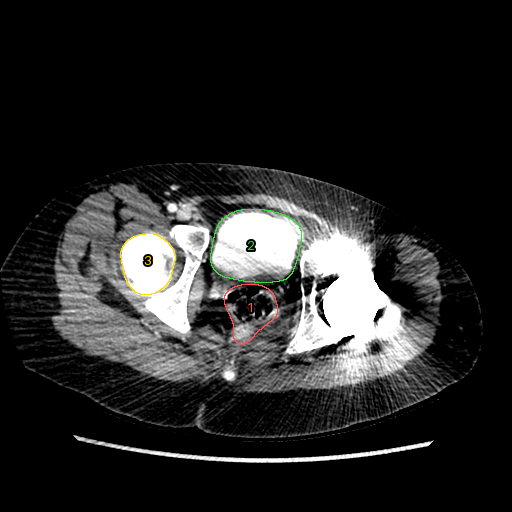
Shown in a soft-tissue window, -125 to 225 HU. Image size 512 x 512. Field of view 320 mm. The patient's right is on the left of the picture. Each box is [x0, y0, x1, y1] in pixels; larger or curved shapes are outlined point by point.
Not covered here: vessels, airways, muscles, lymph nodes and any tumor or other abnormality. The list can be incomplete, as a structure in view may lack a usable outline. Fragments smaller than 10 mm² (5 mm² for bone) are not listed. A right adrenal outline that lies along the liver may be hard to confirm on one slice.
Pediatric CT, axial slice, 10 y, female, with intravenous and oral contrast.
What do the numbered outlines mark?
1: rectum
2: urinary bladder
3: right femoral head
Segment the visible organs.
[{"structure": "urinary bladder", "location": ["outline 241,209 278,212 299,225 299,252 293,271 286,279 272,282 243,281 224,277 213,269 210,253 216,227 226,215"]},
{"structure": "rectum", "location": ["[223, 284, 277, 344]"]},
{"structure": "right femoral head", "location": ["outline 145,233 153,233 163,238 172,247 175,255 169,281 163,288 151,294 137,293 129,286 124,277 120,257 121,248 128,239"]},
{"structure": "other bones", "location": ["outline 188,256 193,262 197,260 199,265 193,275 189,287 186,304 186,316 189,328 183,333 174,329 154,313 146,309 145,302 152,294 159,291 165,291 179,279", "[170, 225, 209, 259]", "[225, 372, 233, 379]", "outline 310,246 316,251 332,254 335,259 351,261 358,258 371,267 377,286 386,296 373,318 374,337 371,340 366,339 357,345 353,343 358,338 349,335 310,350 287,351 293,347 290,343 300,322 302,309 307,324 313,318 309,296 314,285 317,314 329,325 323,314 323,295 339,275 336,272 323,276 321,273 314,274 316,268 312,268 308,261 303,263 302,273 300,260 303,251", "[302, 296, 306, 306]"]},
{"structure": "skin surface", "location": ["outline 174,162 240,164 301,174 360,194 414,224 460,264 475,290 483,330 479,354 470,371 439,394 386,417 331,433 269,441 222,437 195,429 143,423 114,413 33,372 20,354 1,297 1,262 33,218 59,194 118,170"]}]